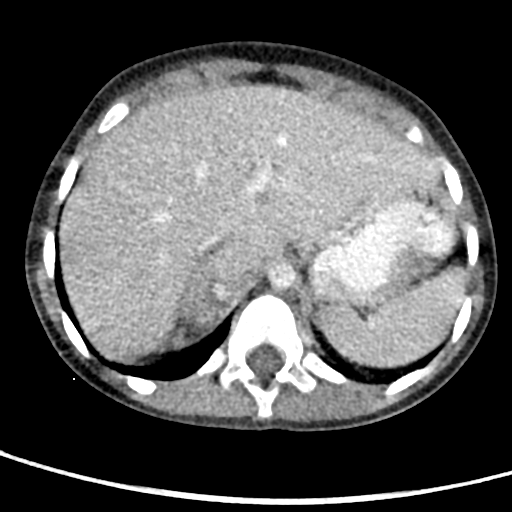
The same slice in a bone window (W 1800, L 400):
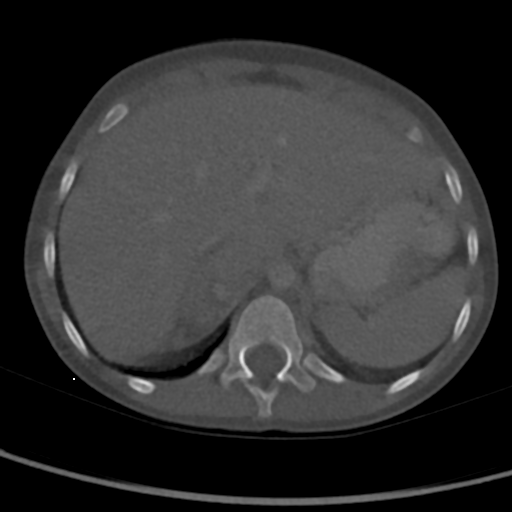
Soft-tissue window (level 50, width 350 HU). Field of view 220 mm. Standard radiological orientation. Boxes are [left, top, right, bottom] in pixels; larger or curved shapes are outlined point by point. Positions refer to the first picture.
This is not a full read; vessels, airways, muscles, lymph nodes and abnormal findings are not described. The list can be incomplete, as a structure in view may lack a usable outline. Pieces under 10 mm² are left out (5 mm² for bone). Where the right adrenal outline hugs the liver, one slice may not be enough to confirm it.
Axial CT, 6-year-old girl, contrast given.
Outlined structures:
| Organ or tissue | Where |
|---|---|
| Vertebral canal | outline 259,345 272,346 277,349 280,353 281,365 274,373 268,375 257,374 252,371 248,366 246,360 248,352 252,348 |
| Right lung | outline 224,331 220,341 211,350 207,358 197,368 181,377 144,377 141,375 135,375 129,372 125,372 123,370 131,369 143,370 146,372 159,372 175,368 180,365 185,365 199,355 204,349 215,342 |
| Liver | outline 244,86 295,90 389,130 435,165 451,205 433,191 417,186 381,201 317,245 295,241 261,245 235,234 223,236 204,250 189,268 171,329 161,335 155,327 139,323 129,333 129,344 135,357 128,361 109,357 93,344 84,331 64,280 60,226 69,196 91,154 131,115 179,96 |
| Spleen | outline 453,264 461,265 465,276 457,313 445,336 410,361 393,366 369,366 354,361 332,343 320,324 317,309 327,304 347,307 363,320 372,320 383,303 |
| Stomach | outline 416,189 433,194 447,208 454,230 451,249 407,285 381,301 350,304 318,297 309,279 309,265 315,252 380,204 |
| Right adrenal | [213, 278, 230, 300] |
| Left adrenal | [300, 285, 318, 326] |
| Right kidney | outline 142,326 152,328 158,334 159,340 156,348 146,351 138,349 133,345 132,333 136,328 |
| Bone | [43, 232, 54, 277]; [59, 159, 77, 199]; outline 62,312 67,316 79,334 87,350 88,354 86,356 75,346 66,333 62,318; [98, 103, 128, 132]; [127, 376, 155, 394]; [198, 350, 224, 375]; outline 266,295 281,300 289,308 302,345 299,364 315,381 315,385 303,391 288,380 278,381 276,374 284,366 286,355 266,338 245,353 246,365 253,373 253,377 247,382 265,392 277,389 270,405 271,414 262,416 259,415 260,407 256,398 244,383 235,378 225,387 221,374 228,365 228,344 243,311 251,302; outline 309,353 315,355 327,366 339,373 345,379 345,381 340,383 330,381 317,375 304,366 302,364 303,360; [386, 368, 430, 395]; [407, 127, 421, 142]; [444, 162, 462, 203]; [452, 298, 471, 341]; [467, 226, 478, 264] |
| Body surface (skin) | outline 223,40 263,40 316,48 355,61 390,78 433,110 475,175 487,205 495,241 497,283 491,315 475,348 456,373 430,396 397,415 360,427 317,432 236,431 159,419 112,399 82,379 58,354 39,320 25,274 26,235 40,183 69,131 97,92 129,66 167,51 |